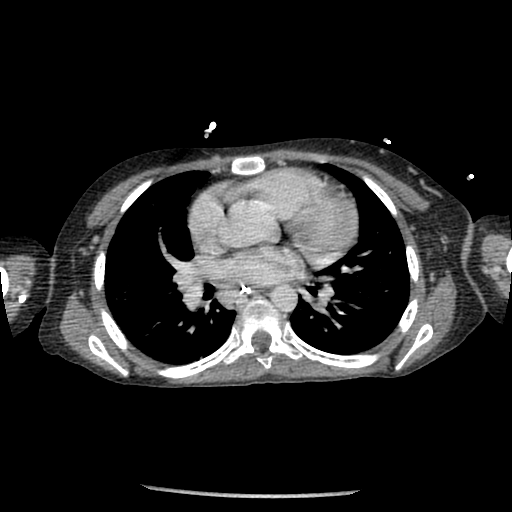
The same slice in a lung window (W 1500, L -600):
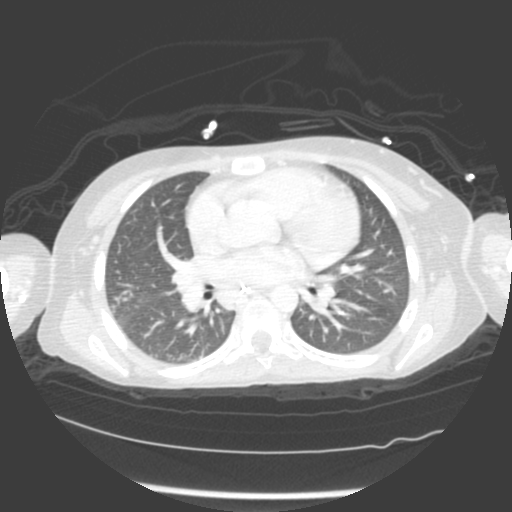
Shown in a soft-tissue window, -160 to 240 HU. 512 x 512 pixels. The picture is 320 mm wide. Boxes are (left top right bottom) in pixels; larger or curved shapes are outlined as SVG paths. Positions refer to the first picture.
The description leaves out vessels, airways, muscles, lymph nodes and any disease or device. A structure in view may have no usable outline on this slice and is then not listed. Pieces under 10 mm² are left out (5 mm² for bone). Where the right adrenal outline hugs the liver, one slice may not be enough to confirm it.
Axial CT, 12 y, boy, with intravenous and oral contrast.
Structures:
| Organ or tissue | Where |
|---|---|
| Right lung | outline M191 171L208 173L185 208L193 256L183 260L171 254L159 231V249L174 270L171 281L190 312L206 316L216 301L235 315L227 337L215 350L186 363H168L138 348L114 318L106 299V256L118 224L140 196L170 176Z; about 54.2 cm² on this slice |
| Heart | outline M286 165L318 168L346 188L357 211L358 230L354 243L323 269L286 283L227 282L208 274L196 260L189 228L190 206L197 193L217 180L254 176Z; about 63.6 cm² on this slice |
| Esophagus | (236 284 265 298); about 1.3 cm² on this slice |
| Spinal canal | (252 331 270 349) |
| Left lung | outline M327 165L358 178L387 209L403 241L409 277L407 302L395 326L378 343L353 353H333L311 345L294 330L290 320L298 304L305 302L328 317L338 329L341 328L342 325L328 309L331 307L342 316L346 314L338 306L343 301L335 297L333 283L336 277L322 272L337 264L339 273L346 275L364 268L359 264L342 262L358 243L360 212L353 192L326 169Z; about 40.1 cm² on this slice |
| Skeleton | (1 267 8 294); outline M92 335L95 336L102 343L107 354L127 372L126 374H123L105 359L92 352L88 343V340Z; (94 253 104 288); outline M103 311L112 319L122 334L126 342V346L124 349L116 344L103 324Z; outline M146 182L150 183L122 211L121 208L126 199L137 188Z; outline M233 328H235L239 336V343L238 345L233 347L217 363L195 374L185 377L174 378L160 373L163 370L185 366L209 356L219 349L228 340Z; outline M265 315L274 316L277 319V325L281 331L280 339L283 342L285 340L284 328L287 323L303 342L322 352L339 356L366 355L375 356L376 358L370 364L357 368L325 364L317 359H311L303 353L295 359L282 352L270 351L269 347L272 337L266 330L259 327L253 332L250 338L253 351L239 355L227 363L225 360L243 343L241 334L246 317L253 316L255 319L260 320Z; (232 157 264 174); (250 300 267 304); (258 357 271 368); outline M365 178L371 180L387 195L395 208L396 212L394 214L367 184Z; outline M425 324L430 325L432 328L431 337L417 347L397 369V365L410 350L414 344L418 332L421 327Z; outline M413 300H415L417 304L413 321L405 331H402L400 320L406 308Z; (406 246 418 280); (506 250 510 271) |
| Outer skin contour | outline M313 137L345 138L385 146L433 179L471 213L501 216L510 221V298L503 312L482 322L445 354L402 376L222 387H152L117 383L50 353L34 329L18 330L10 323L1 300V238L21 235L45 245L52 243L81 196L116 164L160 149L245 146Z |